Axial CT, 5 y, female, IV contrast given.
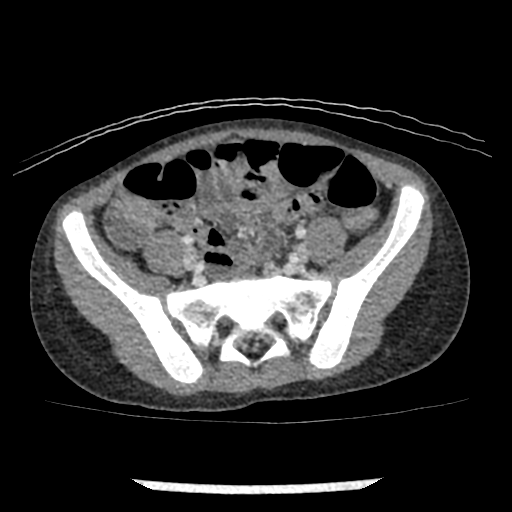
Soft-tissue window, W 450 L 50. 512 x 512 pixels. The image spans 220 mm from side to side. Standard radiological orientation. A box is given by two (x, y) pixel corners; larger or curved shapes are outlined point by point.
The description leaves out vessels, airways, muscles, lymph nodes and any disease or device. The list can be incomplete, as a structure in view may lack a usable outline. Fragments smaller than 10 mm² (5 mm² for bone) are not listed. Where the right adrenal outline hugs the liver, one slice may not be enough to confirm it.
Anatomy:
Large intestine: outline (173, 158) (186, 161) (195, 171) (197, 186) (191, 199) (139, 249) (122, 251) (115, 248) (102, 222) (106, 202) (125, 174) (135, 166) (148, 161) (167, 162); outline (286, 142) (337, 146) (359, 159) (377, 185) (374, 202) (378, 209) (378, 219) (375, 226) (363, 235) (356, 235) (345, 228) (339, 209) (321, 190) (315, 187) (298, 188) (288, 183) (277, 164) (278, 152). Small intestine: outline (238, 138) (278, 142) (275, 166) (282, 180) (295, 189) (319, 191) (338, 212) (307, 216) (294, 223) (286, 233) (285, 251) (265, 261) (254, 273) (210, 281) (205, 274) (206, 263) (198, 254) (196, 239) (179, 233) (173, 226) (199, 188) (197, 171) (184, 155) (199, 146) with a hole (242, 223) (258, 232) (256, 245) (234, 238) (235, 229). The bones are at outline (73, 211) (80, 212) (83, 216) (95, 248) (110, 269) (138, 293) (154, 296) (160, 301) (172, 327) (202, 368) (195, 381) (186, 383) (171, 376) (134, 315) (81, 264) (62, 225) (65, 217); outline (275, 275) (299, 280) (328, 280) (331, 284) (331, 292) (305, 339) (290, 335) (288, 321) (278, 310) (263, 323) (284, 341) (287, 354) (261, 360) (276, 342) (274, 336) (266, 331) (242, 330) (226, 314) (217, 322) (207, 344) (197, 344) (183, 323) (167, 308) (167, 295) (172, 292) (194, 290) (217, 282) (256, 280); (220, 331)-(249, 364); outline (404, 186) (413, 187) (423, 197) (416, 227) (366, 294) (340, 361) (332, 367) (317, 367) (310, 361) (310, 354) (331, 311) (338, 284) (342, 279) (362, 269) (381, 249) (393, 226). The skin surface is at outline (244, 116) (275, 116) (315, 124) (405, 156) (431, 176) (454, 214) (468, 258) (468, 300) (457, 333) (446, 349) (421, 369) (381, 385) (338, 395) (267, 402) (216, 413) (157, 411) (96, 397) (57, 367) (42, 345) (32, 318) (32, 255) (47, 214) (55, 202) (77, 184) (129, 160) (169, 135) (201, 124).